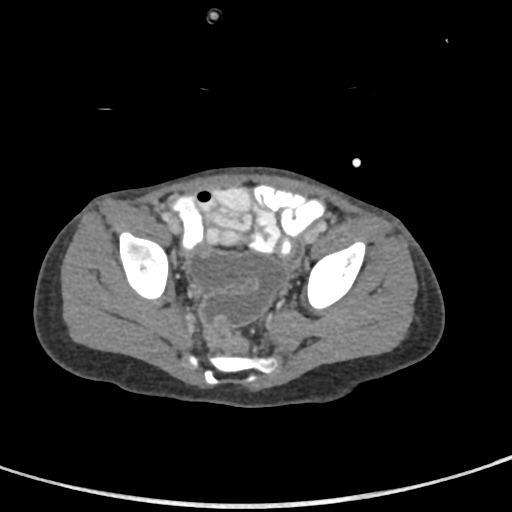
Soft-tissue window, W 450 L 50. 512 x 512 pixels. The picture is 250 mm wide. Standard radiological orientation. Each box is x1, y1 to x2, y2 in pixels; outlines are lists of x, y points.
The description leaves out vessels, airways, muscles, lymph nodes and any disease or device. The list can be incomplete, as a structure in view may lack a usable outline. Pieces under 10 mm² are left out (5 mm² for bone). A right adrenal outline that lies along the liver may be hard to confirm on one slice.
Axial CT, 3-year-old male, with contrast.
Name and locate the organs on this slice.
| Structure | Location |
|---|---|
| Small intestine | outline [255, 184, 277, 186, 320, 198, 325, 211, 314, 224, 293, 237, 283, 259, 243, 244, 211, 245, 201, 240, 182, 253, 183, 224, 166, 203, 170, 195, 201, 188, 230, 189]; 19.5 cm² |
| Large intestine | outline [301, 232, 305, 236, 303, 257, 295, 269, 287, 271, 285, 283, 259, 319, 235, 328, 201, 323, 185, 264, 187, 254, 196, 245, 203, 242, 220, 250, 261, 252, 285, 264, 295, 237]; 16.6 cm² |
| Rectum | outline [204, 328, 222, 328, 229, 332, 244, 337, 249, 345, 247, 353, 234, 354, 212, 350, 203, 338]; 2.2 cm² |
| Bones | outline [126, 232, 137, 238, 155, 243, 165, 254, 167, 259, 167, 277, 163, 291, 158, 297, 152, 299, 144, 297, 128, 281, 120, 256, 120, 237]; x1=189 y1=357 x2=197 y2=366; x1=206 y1=372 x2=215 y2=383; outline [215, 358, 246, 358, 250, 360, 271, 358, 274, 361, 274, 367, 270, 372, 263, 371, 256, 367, 226, 371, 218, 368, 213, 363, 213, 360]; x1=248 y1=376 x2=254 y2=381; outline [357, 242, 360, 242, 364, 246, 364, 253, 351, 286, 341, 297, 325, 307, 315, 307, 312, 305, 308, 298, 308, 281, 312, 269, 324, 257, 343, 250] |
| Skin surface | outline [228, 166, 269, 166, 297, 172, 394, 216, 423, 251, 439, 285, 445, 317, 437, 344, 416, 363, 334, 399, 275, 407, 236, 407, 143, 395, 81, 377, 53, 361, 36, 333, 34, 292, 44, 257, 60, 231, 89, 202, 104, 194] |